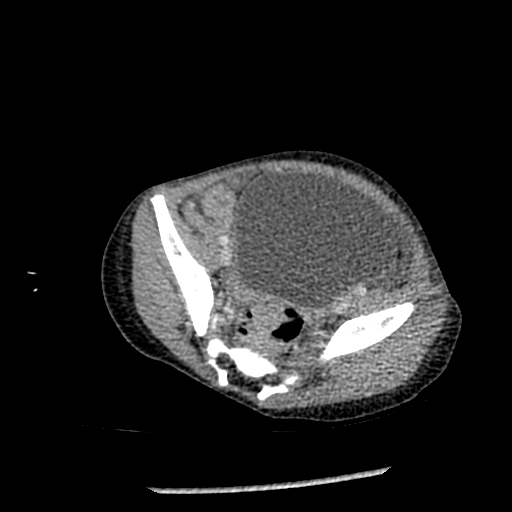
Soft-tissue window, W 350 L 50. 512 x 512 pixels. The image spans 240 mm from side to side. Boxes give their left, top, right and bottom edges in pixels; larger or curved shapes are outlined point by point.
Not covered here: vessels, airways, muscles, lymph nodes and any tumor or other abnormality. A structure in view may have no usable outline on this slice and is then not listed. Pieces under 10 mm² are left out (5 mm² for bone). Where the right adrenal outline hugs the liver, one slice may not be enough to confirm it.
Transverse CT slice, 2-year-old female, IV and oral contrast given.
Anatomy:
Urinary bladder: outline (286, 170) (334, 176) (361, 188) (386, 206) (402, 224) (411, 244) (413, 263) (405, 285) (398, 289) (382, 289) (355, 284) (338, 297) (311, 306) (289, 303) (251, 286) (240, 270) (234, 250) (240, 201) (253, 180) (267, 173)
Rectum: outline (260, 296) (299, 310) (309, 316) (310, 325) (303, 339) (284, 357) (269, 357) (242, 342) (236, 335) (234, 323) (240, 308) (249, 300)
Skeleton: outline (156, 195) (164, 197) (168, 213) (182, 243) (197, 263) (205, 269) (209, 277) (213, 304) (203, 335) (199, 335) (193, 325) (185, 298) (163, 248) (154, 205) (151, 201); outline (213, 339) (219, 340) (228, 349) (247, 349) (250, 352) (256, 354) (258, 357) (269, 362) (274, 367) (275, 370) (270, 373) (268, 372) (259, 376) (246, 374) (238, 368) (236, 362) (225, 351) (219, 351) (215, 356) (212, 356) (208, 352) (207, 348) (210, 341); outline (210, 360) (214, 360) (215, 365) (219, 369) (225, 371) (227, 381) (225, 385) (220, 384) (218, 370) (212, 364) (209, 363); left=258, top=384, right=287, bottom=399; left=286, top=377, right=295, bottom=383; outline (406, 302) (409, 302) (412, 306) (409, 315) (399, 327) (380, 341) (356, 352) (329, 358) (323, 356) (332, 336) (344, 322) (356, 317) (377, 313)
Outer skin contour: outline (287, 150) (329, 152) (371, 169) (405, 200) (429, 241) (459, 309) (459, 335) (442, 373) (421, 393) (401, 405) (344, 421) (269, 417) (144, 355) (125, 339) (108, 311) (101, 284) (102, 258) (114, 226) (134, 198) (168, 180) (244, 158)